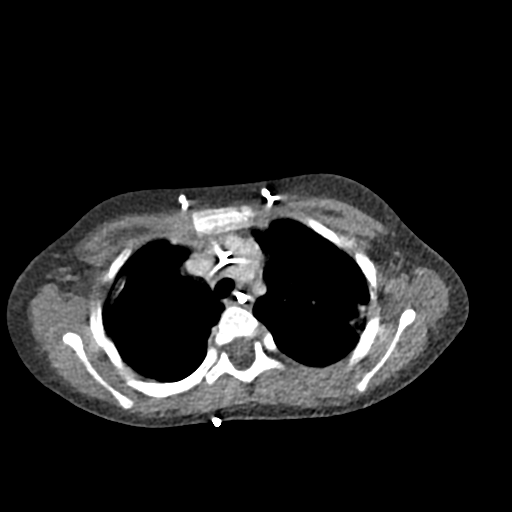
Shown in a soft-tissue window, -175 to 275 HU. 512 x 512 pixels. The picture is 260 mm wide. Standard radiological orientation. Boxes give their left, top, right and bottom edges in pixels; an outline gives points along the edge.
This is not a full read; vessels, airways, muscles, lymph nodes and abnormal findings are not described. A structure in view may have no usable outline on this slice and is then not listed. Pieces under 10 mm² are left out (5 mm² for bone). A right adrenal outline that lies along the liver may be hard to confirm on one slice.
Pediatric CT, axial slice, boy aged 3, with contrast.
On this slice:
The right lung is at outline (155, 240) (165, 240) (188, 250) (181, 269) (194, 280) (211, 288) (225, 278) (233, 283) (233, 288) (221, 301) (223, 309) (210, 330) (202, 361) (177, 381) (159, 381) (135, 371) (121, 357) (103, 320) (106, 300) (114, 298) (123, 287) (122, 267) (137, 250). Vertebral canal at left=227, top=337, right=255, bottom=370. Esophagus at left=231, top=286, right=252, bottom=308. Left lung: outline (279, 220) (296, 222) (331, 243) (357, 265) (365, 281) (368, 299) (365, 303) (356, 304) (357, 315) (348, 321) (358, 336) (357, 341) (331, 363) (308, 365) (290, 357) (278, 347) (270, 330) (254, 314) (254, 305) (268, 290) (264, 270) (270, 260) (270, 252) (260, 244) (258, 235). Bone at outline (68, 332) (74, 333) (79, 336) (82, 342) (83, 351) (90, 366) (109, 387) (131, 401) (132, 403) (129, 407) (124, 407) (113, 393) (105, 385) (97, 380) (88, 370) (85, 363) (76, 353) (76, 351) (64, 342) (63, 336); outline (98, 308) (100, 310) (103, 335) (115, 348) (121, 362) (121, 369) (114, 364) (106, 351) (96, 343) (93, 337) (93, 334) (90, 329) (91, 317) (92, 314); outline (127, 251) (129, 251) (127, 256) (112, 277) (109, 278) (107, 274) (112, 264) (121, 254); outline (256, 342) (260, 344) (263, 353) (280, 366) (265, 369) (249, 381) (241, 380) (230, 373) (224, 372) (211, 383) (208, 383) (204, 375) (199, 382) (191, 387) (163, 397) (148, 395) (129, 385) (127, 382) (127, 376) (136, 381) (147, 383) (163, 384) (178, 382) (192, 374) (202, 364) (208, 351) (212, 348) (216, 352) (216, 358) (208, 368) (208, 371) (218, 362) (222, 353) (226, 354) (228, 360) (236, 370) (245, 371) (255, 361); left=192, top=207, right=256, bottom=232; left=216, top=306, right=257, bottom=344; left=264, top=333, right=275, bottom=349; outline (309, 220) (313, 220) (332, 231) (339, 238) (342, 238) (344, 242) (351, 243) (348, 245) (343, 243) (340, 245) (332, 241) (315, 230) (308, 223); outline (376, 317) (378, 319) (378, 326) (382, 331) (379, 331) (375, 335) (367, 352) (356, 361) (351, 363) (350, 361) (354, 351) (360, 341) (366, 326) (373, 318); left=356, top=253, right=376, bottom=286; outline (407, 309) (413, 310) (415, 313) (415, 317) (401, 331) (393, 349) (383, 363) (369, 378) (365, 387) (362, 390) (358, 389) (357, 385) (365, 375) (370, 372) (380, 362) (385, 355) (396, 335) (401, 315). Body surface (skin) at outline (308, 173) (342, 176) (374, 192) (452, 267) (463, 284) (467, 315) (460, 331) (429, 367) (397, 392) (362, 409) (326, 417) (141, 427) (112, 421) (74, 405) (42, 384) (20, 359) (5, 323) (5, 308) (12, 287) (40, 251) (98, 203) (133, 190) (231, 184).